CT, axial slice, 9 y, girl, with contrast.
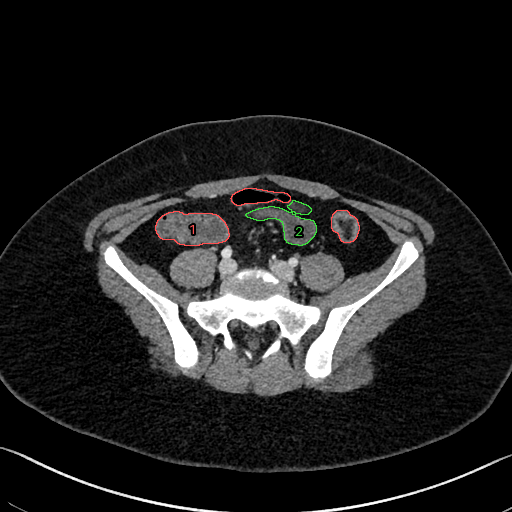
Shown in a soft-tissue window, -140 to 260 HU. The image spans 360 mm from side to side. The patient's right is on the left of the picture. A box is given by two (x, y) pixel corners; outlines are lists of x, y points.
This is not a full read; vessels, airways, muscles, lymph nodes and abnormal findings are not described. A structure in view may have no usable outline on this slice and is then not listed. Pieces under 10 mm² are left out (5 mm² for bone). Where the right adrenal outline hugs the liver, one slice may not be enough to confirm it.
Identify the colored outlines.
1: large bowel
2: small bowel
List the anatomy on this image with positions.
- Small bowel: outline (292, 200) (306, 204) (311, 208) (311, 211) (308, 214) (296, 213) (295, 215) (301, 218) (313, 220) (316, 225) (316, 232) (314, 236) (307, 243) (302, 245) (286, 242) (284, 239) (282, 222) (278, 219) (268, 218) (264, 220) (256, 220) (245, 215) (252, 210) (268, 206) (279, 207) (290, 212) (291, 210) (287, 207) (287, 205)
- Large bowel: (155, 211)-(229, 245); (230, 188)-(290, 205); (331, 210)-(359, 242)
- Bone: outline (110, 246) (115, 250) (125, 267) (139, 281) (152, 291) (177, 305) (178, 318) (193, 340) (197, 350) (197, 359) (193, 365) (183, 367) (175, 360) (174, 345) (170, 333) (158, 311) (143, 294) (106, 263) (104, 253); outline (227, 293) (254, 301) (265, 300) (278, 294) (297, 304) (315, 307) (320, 313) (317, 321) (310, 325) (294, 344) (287, 337) (281, 336) (280, 326) (273, 319) (253, 326) (241, 319) (232, 318) (226, 324) (232, 343) (230, 349) (225, 345) (222, 333) (211, 333) (187, 312) (191, 302) (214, 300); (237, 271)-(251, 279); (256, 271)-(278, 283); (263, 341)-(279, 357); outline (407, 241) (413, 244) (418, 256) (398, 276) (386, 284) (351, 315) (334, 346) (331, 355) (330, 372) (323, 377) (312, 377) (305, 369) (306, 356) (310, 346) (324, 330) (329, 313) (334, 308) (356, 302) (376, 288) (390, 272) (402, 246)
- Body surface (skin): outline (264, 114) (317, 120) (377, 140) (424, 167) (477, 217) (511, 270) (511, 375) (487, 410) (455, 434) (391, 459) (331, 471) (245, 473) (169, 463) (123, 449) (47, 418) (2, 385) (0, 253) (20, 227) (72, 181) (150, 136) (194, 122)